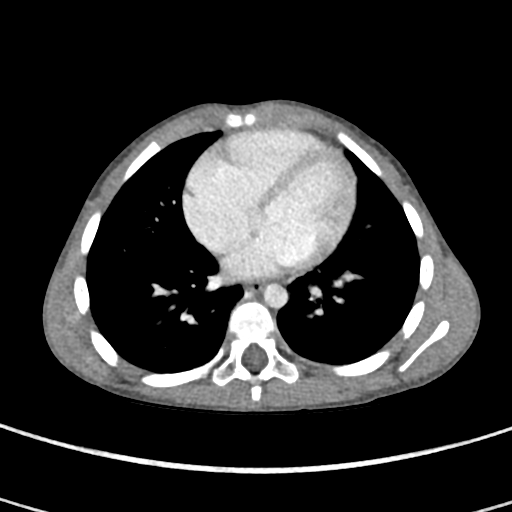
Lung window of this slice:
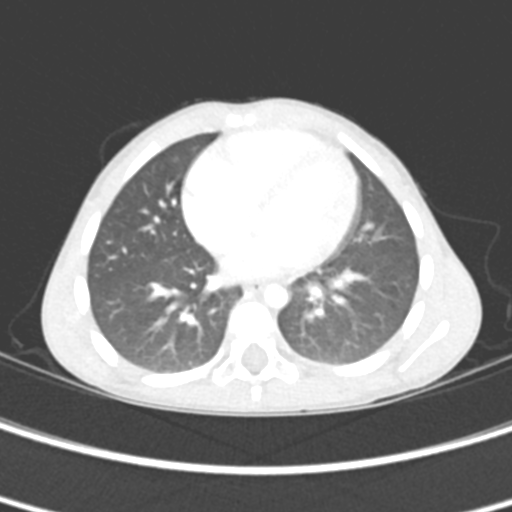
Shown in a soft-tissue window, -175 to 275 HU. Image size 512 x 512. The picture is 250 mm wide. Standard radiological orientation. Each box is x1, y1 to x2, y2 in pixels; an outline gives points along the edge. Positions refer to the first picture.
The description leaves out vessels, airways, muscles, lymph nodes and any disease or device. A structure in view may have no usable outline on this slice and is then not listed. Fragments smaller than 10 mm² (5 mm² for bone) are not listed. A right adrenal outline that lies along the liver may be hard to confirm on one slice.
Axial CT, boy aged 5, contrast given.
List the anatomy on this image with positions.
[{"structure": "spinal canal", "location": ["outline [251, 344, 257, 344, 265, 351, 266, 363, 260, 368, 250, 369, 247, 368, 243, 363, 242, 354, 244, 350]"]},
{"structure": "right lung", "location": ["outline [206, 132, 218, 135, 193, 160, 185, 174, 181, 187, 181, 213, 193, 239, 217, 265, 216, 271, 205, 277, 203, 292, 208, 294, 221, 288, 239, 286, 242, 293, 229, 310, 223, 338, 210, 359, 180, 371, 155, 371, 123, 357, 100, 330, 90, 306, 86, 278, 88, 255, 102, 218, 122, 187, 151, 158, 171, 144] with a hole [152, 281, 169, 289, 174, 287, 180, 293, 167, 298, 151, 298, 149, 284] with a hole [186, 306, 199, 322, 198, 326, 189, 326, 178, 320, 179, 312]"]},
{"structure": "left lung", "location": ["outline [349, 153, 384, 184, 401, 207, 415, 238, 419, 276, 403, 322, 380, 347, 356, 361, 330, 363, 296, 352, 278, 327, 278, 313, 290, 300, 290, 285, 309, 272, 319, 272, 321, 264, 338, 249, 350, 229, 358, 206, 358, 176, 348, 158] with a hole [345, 269, 364, 278, 340, 290, 332, 289, 330, 281] with a hole [309, 282, 318, 283, 324, 290, 324, 315, 310, 320, 306, 314, 314, 305, 307, 300, 305, 287] with a hole [334, 293, 346, 302, 336, 304, 331, 298]"]},
{"structure": "heart", "location": ["outline [264, 128, 301, 130, 339, 151, 349, 162, 355, 179, 353, 208, 341, 237, 320, 262, 284, 275, 237, 281, 221, 271, 216, 257, 193, 235, 183, 211, 183, 192, 190, 170, 210, 146, 238, 132]"]},
{"structure": "esophagus", "location": ["x1=247 y1=281 x2=264 y2=294"]},
{"structure": "bones", "location": ["outline [78, 277, 83, 278, 87, 287, 88, 306, 84, 313, 81, 313, 78, 309, 74, 296, 74, 283]", "x1=81 y1=213 x2=99 y2=253", "outline [93, 331, 101, 335, 115, 352, 117, 356, 115, 365, 109, 364, 94, 347, 91, 338, 91, 333]", "outline [152, 142, 155, 142, 160, 148, 125, 179, 124, 177, 126, 171, 131, 163]", "outline [220, 349, 223, 350, 221, 356, 208, 368, 204, 374, 196, 379, 174, 386, 166, 387, 152, 386, 145, 383, 142, 380, 143, 378, 153, 374, 174, 374, 199, 368, 213, 360]", "outline [248, 302, 262, 305, 269, 313, 274, 328, 266, 337, 272, 338, 277, 353, 295, 366, 298, 374, 295, 381, 288, 383, 276, 376, 268, 379, 257, 377, 268, 364, 268, 356, 266, 351, 254, 341, 250, 342, 243, 350, 240, 358, 240, 363, 254, 379, 244, 380, 234, 377, 223, 385, 214, 382, 214, 371, 230, 356, 231, 344, 238, 338, 236, 333, 230, 330, 232, 314, 239, 306]", "x1=227 y1=114 x2=255 y2=126", "x1=251 y1=386 x2=261 y2=400", "outline [384, 351, 388, 352, 388, 356, 383, 363, 374, 370, 365, 374, 345, 376, 338, 374, 334, 369, 354, 364]", "outline [340, 133, 347, 136, 359, 146, 376, 163, 381, 174, 377, 174, 373, 171, 353, 151, 344, 144, 338, 137]", "outline [444, 320, 449, 324, 447, 332, 442, 337, 427, 346, 404, 370, 401, 371, 399, 368, 429, 338, 438, 325]", "x1=403 y1=202 x2=423 y2=236", "outline [419, 302, 423, 302, 424, 305, 421, 319, 413, 332, 408, 337, 404, 337, 403, 326, 406, 318, 412, 308]", "x1=420 y1=255 x2=433 y2=289"]},
{"structure": "skin surface", "location": ["outline [265, 100, 293, 100, 335, 114, 376, 140, 403, 167, 477, 294, 479, 323, 467, 350, 432, 381, 400, 393, 383, 395, 350, 407, 322, 406, 282, 411, 226, 411, 152, 403, 110, 393, 73, 373, 60, 362, 48, 344, 42, 310, 60, 253, 100, 175, 133, 140, 177, 112, 201, 104, 242, 105]"]}]